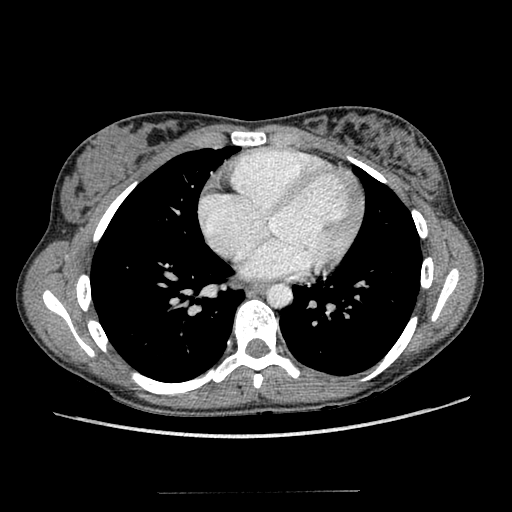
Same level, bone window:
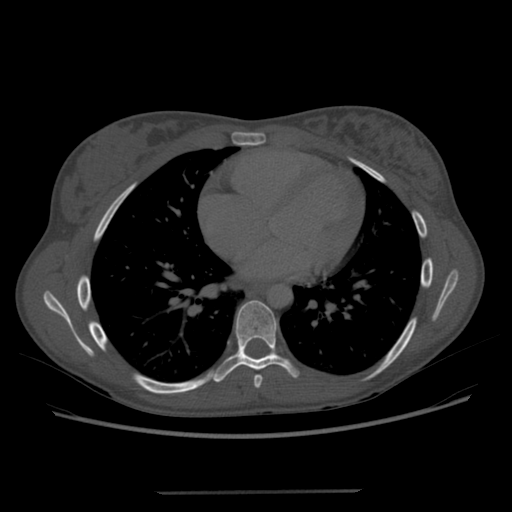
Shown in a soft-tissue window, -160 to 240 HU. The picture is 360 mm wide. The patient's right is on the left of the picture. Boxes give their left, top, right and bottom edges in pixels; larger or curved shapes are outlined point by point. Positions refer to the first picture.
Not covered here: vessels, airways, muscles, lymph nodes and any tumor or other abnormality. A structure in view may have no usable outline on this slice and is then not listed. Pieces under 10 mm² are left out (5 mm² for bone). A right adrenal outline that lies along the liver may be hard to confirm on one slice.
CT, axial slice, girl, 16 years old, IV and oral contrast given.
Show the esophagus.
At left=250, top=283, right=261, bottom=291.
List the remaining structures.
Spinal canal: outline (254, 339) (261, 339) (266, 344) (269, 351) (266, 354) (259, 357) (253, 357) (248, 354) (246, 352) (246, 346) (250, 341)
Right lung: outline (224, 148) (232, 148) (233, 151) (207, 173) (197, 197) (195, 213) (203, 242) (228, 266) (229, 272) (220, 281) (206, 283) (198, 289) (177, 289) (168, 299) (165, 310) (180, 311) (183, 325) (188, 318) (202, 312) (207, 300) (225, 296) (233, 304) (230, 330) (221, 353) (209, 366) (188, 378) (160, 379) (130, 363) (104, 329) (92, 295) (94, 256) (115, 214) (142, 182) (178, 156) with a hole (171, 206) (178, 208) (181, 214) (177, 216) with a hole (158, 261) (172, 263) (180, 278) (166, 289) (155, 284) (162, 278); about 103.4 cm² on this slice
Left lung: outline (360, 171) (387, 187) (408, 211) (420, 251) (419, 284) (409, 316) (385, 353) (364, 369) (338, 374) (299, 360) (288, 346) (280, 320) (294, 302) (295, 288) (325, 287) (329, 278) (356, 251) (366, 212) (366, 190) (358, 173) with a hole (359, 279) (365, 279) (370, 286) (355, 289) (353, 284) with a hole (310, 299) (318, 303) (315, 309) (306, 308) with a hole (327, 301) (338, 307) (330, 320) (323, 313) with a hole (347, 305) (351, 306) (347, 320) (341, 313); about 73.1 cm² on this slice
Heart: outline (257, 146) (306, 152) (348, 168) (357, 177) (365, 198) (361, 224) (341, 260) (328, 273) (302, 282) (251, 280) (232, 268) (204, 240) (198, 219) (202, 189) (212, 173) (228, 158); about 89.4 cm² on this slice
Right breast: outline (159, 112) (205, 114) (221, 118) (226, 123) (201, 127) (163, 147) (108, 191) (81, 223) (50, 226) (56, 180) (72, 152) (107, 126) (127, 118); about 39.5 cm² on this slice
Left breast: outline (331, 107) (380, 109) (398, 116) (420, 132) (436, 151) (445, 171) (452, 196) (451, 216) (447, 219) (439, 217) (402, 177) (365, 155) (278, 119); about 36.3 cm² on this slice
Skeleton: outline (46, 290) (48, 290) (64, 307) (77, 335) (85, 344) (93, 350) (94, 354) (92, 356) (90, 356) (78, 343) (67, 322) (59, 314) (49, 309) (44, 303) (43, 294); outline (82, 276) (86, 276) (88, 278) (90, 288) (90, 300) (86, 309) (83, 309) (80, 306) (76, 294) (76, 286) (79, 279); outline (91, 321) (97, 322) (105, 334) (107, 339) (105, 343) (105, 350) (101, 349) (98, 346) (89, 332) (88, 324); outline (134, 182) (134, 187) (119, 204) (102, 234) (98, 239) (95, 240) (93, 238) (95, 229) (106, 210) (112, 202); outline (250, 300) (258, 300) (271, 310) (277, 325) (273, 351) (282, 358) (289, 358) (294, 363) (299, 372) (297, 377) (291, 376) (276, 364) (270, 364) (257, 370) (239, 365) (218, 382) (210, 379) (192, 390) (174, 394) (151, 392) (134, 379) (134, 376) (139, 374) (157, 382) (171, 384) (197, 380) (211, 371) (214, 372) (238, 350) (235, 322) (239, 309) with a hole (252, 338) (261, 338) (272, 351) (260, 358) (249, 356) (244, 350); outline (236, 131) (262, 132) (265, 136) (265, 141) (257, 145) (236, 145) (232, 142) (232, 133); left=253, top=374, right=262, bottom=387; outline (348, 157) (358, 160) (374, 169) (384, 177) (385, 181) (380, 181) (375, 178) (364, 169) (350, 161); outline (412, 318) (416, 319) (416, 324) (412, 336) (407, 345) (388, 366) (374, 376) (368, 379) (364, 379) (371, 374) (385, 359) (385, 357) (396, 343); outline (414, 210) (418, 212) (425, 220) (427, 234) (424, 237) (422, 237) (418, 233) (416, 224) (412, 216) (412, 212); outline (428, 258) (431, 259) (433, 264) (433, 275) (431, 284) (428, 287) (425, 287) (421, 284) (421, 272) (422, 265) (424, 261); outline (453, 269) (455, 269) (458, 273) (458, 279) (455, 287) (446, 298) (438, 316) (434, 320) (432, 320) (432, 315) (436, 308) (446, 278)
Outer skin contour: outline (334, 106) (385, 110) (403, 118) (425, 136) (444, 165) (457, 208) (481, 256) (483, 284) (473, 313) (457, 336) (420, 369) (383, 391) (339, 407) (294, 413) (180, 417) (142, 411) (117, 401) (61, 367) (36, 343) (18, 312) (18, 279) (48, 225) (52, 194) (60, 170) (84, 140) (118, 120) (149, 112) (197, 112) (240, 120) (265, 120)